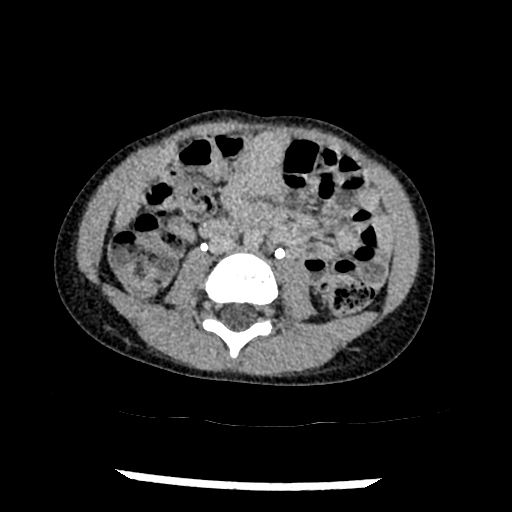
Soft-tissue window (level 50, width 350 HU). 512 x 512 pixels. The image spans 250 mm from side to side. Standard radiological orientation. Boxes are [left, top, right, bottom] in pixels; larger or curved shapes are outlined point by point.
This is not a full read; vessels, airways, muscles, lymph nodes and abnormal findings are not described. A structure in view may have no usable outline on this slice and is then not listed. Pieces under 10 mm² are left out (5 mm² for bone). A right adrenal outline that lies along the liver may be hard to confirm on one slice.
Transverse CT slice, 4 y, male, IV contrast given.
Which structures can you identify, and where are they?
- Large bowel: outline 231,131 244,131 250,135 245,167 217,193 191,195 181,201 182,212 166,220 166,229 180,235 186,245 175,275 157,295 147,298 132,295 110,264 108,240 111,234 128,226 145,189 181,148 196,140; [326, 280, 375, 315]
- Liver: outline 172,144 176,146 176,152 156,173 142,191 133,215 128,223 122,229 117,229 114,223 120,201 125,190 137,175 155,157
- Small bowel: outline 262,131 282,132 322,142 351,155 364,168 387,217 392,240 387,275 377,292 368,281 354,278 337,279 325,291 311,287 286,250 267,243 255,227 238,236 220,234 200,239 192,248 181,234 168,229 168,220 183,213 184,200 192,196 218,194 243,172 248,165 252,138
- Bone: outline 206,319 214,319 233,332 244,331 255,323 265,321 268,321 270,323 271,329 270,332 266,335 257,335 250,339 239,349 237,355 235,357 232,357 230,355 230,348 226,342 216,333 204,328 203,322; outline 237,253 251,254 268,266 277,289 277,295 270,302 266,304 247,301 217,302 209,296 205,288 209,276 223,259
- Body surface (skin): outline 223,109 301,116 330,123 386,156 416,187 427,210 433,234 433,285 419,329 407,347 385,366 355,379 318,385 265,385 191,377 143,363 106,347 89,335 65,307 55,279 55,247 64,218 87,181 111,156 135,140 195,114